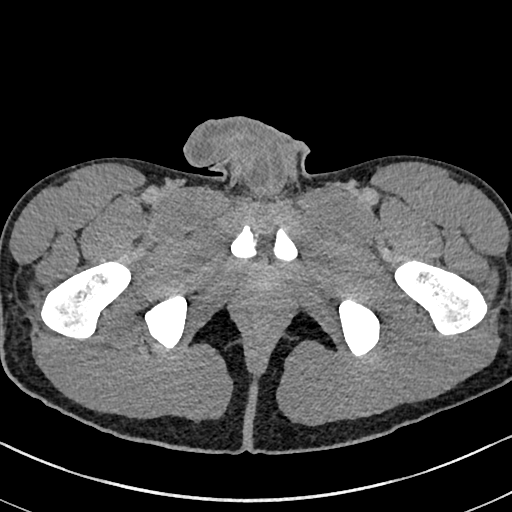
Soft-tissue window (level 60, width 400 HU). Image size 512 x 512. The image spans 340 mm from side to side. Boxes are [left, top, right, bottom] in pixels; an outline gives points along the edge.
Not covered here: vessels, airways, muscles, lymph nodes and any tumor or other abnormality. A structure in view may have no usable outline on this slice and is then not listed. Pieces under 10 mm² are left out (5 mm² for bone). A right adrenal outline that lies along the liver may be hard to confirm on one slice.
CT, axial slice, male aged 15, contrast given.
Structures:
- Right proximal femur: outline 107,262 122,264 129,271 130,279 126,287 99,312 91,334 87,337 75,337 49,327 41,317 48,294 72,276
- Prostate: outline 262,266 269,266 273,268 277,273 278,284 271,291 264,291 256,282 255,273
- Left proximal femur: outline 411,261 451,272 468,282 483,297 486,305 483,316 463,332 451,335 441,333 430,312 406,293 395,280 396,270 402,264
- Other bones: outline 176,295 183,297 186,302 184,328 175,345 171,348 167,348 151,335 145,320 145,315 154,306; outline 245,225 249,226 250,231 253,235 253,239 255,241 254,249 256,252 254,255 250,257 240,258 232,253 231,244 242,231; outline 280,228 286,233 286,235 291,240 297,250 297,255 293,259 288,261 280,259 274,253 276,234; outline 347,299 351,299 370,310 379,322 378,340 371,349 360,356 355,355 349,348 341,325 339,306
- Skin surface: outline 236,116 258,120 301,142 307,152 307,165 314,172 331,172 376,158 406,155 457,166 487,183 511,211 511,382 377,439 336,449 288,455 188,453 127,441 67,417 18,387 1,370 0,364 0,232 1,225 20,198 46,176 89,160 131,158 168,168 182,168 186,164 186,142 200,124 215,118